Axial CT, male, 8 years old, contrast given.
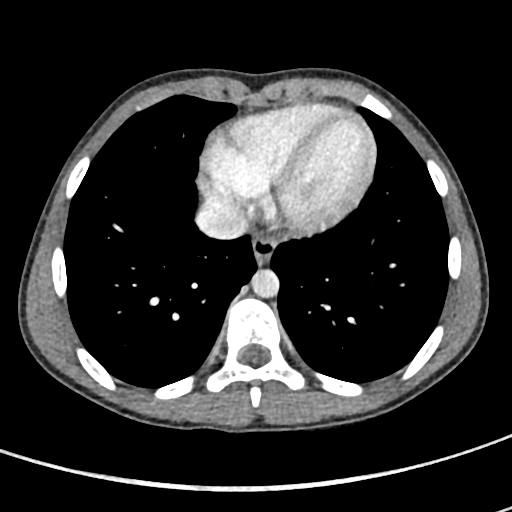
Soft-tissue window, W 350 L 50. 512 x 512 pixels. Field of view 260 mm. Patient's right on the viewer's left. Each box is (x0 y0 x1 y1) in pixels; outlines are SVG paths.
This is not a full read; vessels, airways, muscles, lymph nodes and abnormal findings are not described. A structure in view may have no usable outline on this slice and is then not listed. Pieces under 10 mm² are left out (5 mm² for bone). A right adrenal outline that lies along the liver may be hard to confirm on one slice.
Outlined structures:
Right lung: outline M175 96L230 104L235 109L218 121L203 139L197 155V169L191 180L195 192L192 221L199 232L212 240L247 237L255 270L227 304L219 330L197 368L176 381L147 387L111 373L82 342L68 304L64 239L72 201L98 153L135 114Z with a hole M114 220L127 232L126 234L117 232L109 225Z with a hole M153 295L161 299L151 308L147 301Z; area 92.9 cm²
Heart: outline M308 103L338 106L355 112L374 138L373 175L357 205L344 218L315 233L286 240L272 239L255 233L233 207L208 202L202 197L196 183L200 157L208 137L217 126L238 116Z; area 48.3 cm²
Vertebral canal: (245 346 265 366)
Esophagus: (253 238 275 265); area 1.2 cm²
Left lung: outline M362 109L388 122L407 141L431 179L447 227V287L433 328L406 363L374 379L347 381L315 369L296 348L280 316V276L272 268V257L281 244L293 240H314L328 234L360 207L370 191L376 178L378 141Z with a hole M321 301L328 302L332 311L326 312L321 308L318 305Z with a hole M347 315L354 316L358 324H349L345 320Z; area 70.8 cm²
Bone: (51 248 66 295); outline M84 158H87L88 160L87 169L77 188L69 197L66 194V189L70 174L75 166Z; outline M79 349H82L87 352L106 371L114 385L113 389L103 386L87 372L78 357Z; outline M189 377L192 379L191 387L189 391L186 393L174 398L167 399H162L156 396V392L160 388Z; outline M245 299L258 300L273 313L279 332L277 345L287 365L303 378V385L300 388L292 389L278 379L254 378L247 381H232L218 391L208 389V379L226 362L229 312L235 304Z with a hole M252 343H260L268 347L272 356L267 364L257 369L239 364L235 359L242 346Z; (250 387 260 406); outline M317 374H321L337 380L355 384L361 389V391L357 395L353 396H345L333 393L324 388L323 382L317 376Z; (362 95 390 117); outline M438 327H441L442 335L436 348L425 363L414 374L404 378V374L409 365Z; outline M429 161H432L444 175L447 183V191L443 195L439 193L434 184L428 169Z; (448 238 461 277)
Body surface (skin): outline M308 67L345 70L386 89L421 121L453 166L479 230L489 285L485 322L466 357L438 382L389 413L351 425L290 433L233 434L149 427L106 409L51 376L31 354L22 336L18 319L19 285L44 205L65 162L87 130L122 93L158 74L191 68L271 72Z